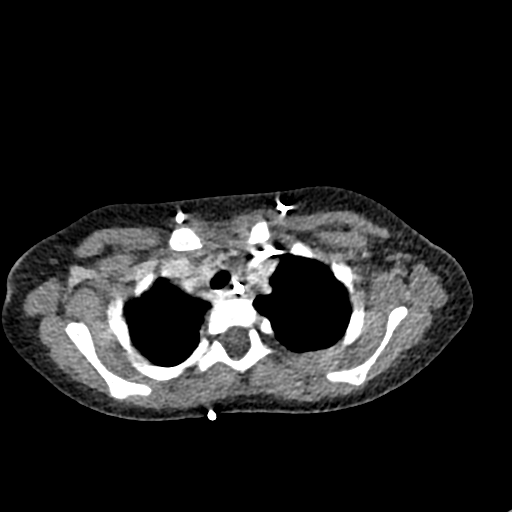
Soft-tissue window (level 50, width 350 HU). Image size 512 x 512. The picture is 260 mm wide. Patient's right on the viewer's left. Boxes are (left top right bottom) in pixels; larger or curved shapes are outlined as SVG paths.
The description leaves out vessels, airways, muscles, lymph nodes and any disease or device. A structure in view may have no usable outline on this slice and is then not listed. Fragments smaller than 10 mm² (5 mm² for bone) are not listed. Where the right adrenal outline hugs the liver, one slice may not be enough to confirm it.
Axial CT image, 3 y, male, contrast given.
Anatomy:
Right lung: outline M159 278L207 305L198 330L196 347L183 361L170 366L152 362L135 346L127 319L126 309L129 303L146 292Z. Vertebral canal at outline M234 325L240 326L244 329L247 332L250 340L249 349L244 356L239 359H235L227 353L224 349L221 339L222 334L225 330Z. Esophagus at outline M236 278H243L250 284V295L246 297H230L227 295V288L230 282Z. Left lung: outline M286 254L321 264L345 292L350 309L349 319L343 333L326 347L305 351L290 349L276 336L270 320L254 304L259 296H267L273 291L270 280Z. Bone: outline M73 322L81 323L88 329L95 355L99 362L109 372L128 382L147 386L150 389L149 393L146 395L129 394L121 398L112 395L105 379L68 335L66 328L68 324Z; outline M118 300H120L121 302L119 316L125 324L128 336V344L131 352H129L125 348L110 327L109 320L111 317L108 311L111 307L116 306Z; outline M253 329L257 333L261 344L269 351L243 370L236 369L219 360L202 370L196 360L185 366L174 377L157 380L142 373L134 365V363H138L163 368L178 366L193 354L203 340L207 342L206 350L202 354L203 356L211 349L213 343L217 341L231 360L238 361L246 355L251 347L249 333Z; (136 274 152 293); outline M181 228H187L191 230L199 239L201 246L191 250H176L172 248L170 245V239L173 233Z; outline M235 298L238 300L247 299L251 301L250 304L255 312V319L247 326L230 325L222 332L211 333L209 331V324L210 317L215 304H218L224 300Z; (250 224 267 243); (261 319 271 332); (296 243 312 256); outline M401 306L407 310V313L399 321L392 331L387 343L367 370L362 382L359 384H355L348 381H333L327 377L329 373L350 370L366 362L376 352L384 339L390 313L394 309Z; (332 263 352 289); outline M355 310H361L363 312L362 327L358 335L351 342L344 343L348 326L352 314Z. Body surface (skin): outline M309 186L346 188L384 205L449 253L463 270L471 289L470 313L452 340L416 375L376 399L319 413L251 412L164 421L125 419L91 409L62 393L26 363L1 334L0 307L4 295L1 290L12 266L33 245L88 212L118 203L279 192Z.